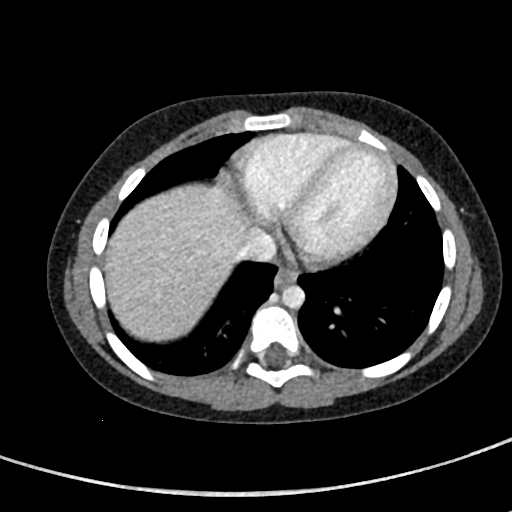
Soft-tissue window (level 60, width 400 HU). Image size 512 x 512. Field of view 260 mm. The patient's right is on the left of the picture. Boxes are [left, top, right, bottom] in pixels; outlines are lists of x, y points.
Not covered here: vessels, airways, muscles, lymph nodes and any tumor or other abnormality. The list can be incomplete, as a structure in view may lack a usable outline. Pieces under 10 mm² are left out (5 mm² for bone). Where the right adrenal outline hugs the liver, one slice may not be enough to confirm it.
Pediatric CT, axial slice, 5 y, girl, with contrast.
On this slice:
[{"structure": "liver", "location": ["outline 200,183 216,184 225,189 255,221 248,229 239,257 196,322 185,333 171,339 140,339 118,322 108,300 105,287 108,244 122,220 144,201 176,188"]},
{"structure": "right lung", "location": ["outline 248,263 269,264 276,268 271,280 271,291 252,313 239,346 218,367 209,370 177,367 173,364 175,356 168,360 167,366 153,367 137,357 121,338 120,331 129,340 158,355 180,348 204,325 237,272 with a hole 227,314 232,321 230,326 224,328 228,337 217,339 215,333", "outline 245,132 249,134 249,137 231,151 214,174 191,175 172,182 145,195 121,212 126,199 142,180 166,158 213,138"]},
{"structure": "heart", "location": ["outline 286,132 315,132 361,142 387,155 395,166 395,199 383,226 356,252 324,268 310,270 291,263 272,231 219,179 223,165 239,147 260,136"]},
{"structure": "spinal canal", "location": ["outline 273,343 278,343 283,346 288,354 287,361 281,367 270,366 265,361 265,351 267,347"]},
{"structure": "esophagus", "location": ["[277, 269, 295, 285]"]},
{"structure": "left lung", "location": ["outline 400,168 421,191 439,229 443,262 441,284 422,329 396,355 369,365 338,365 320,355 300,328 298,318 308,296 298,281 306,274 333,272 339,284 340,271 364,257 388,227 400,190 with a hole 410,208 413,212 404,229 401,223 with a hole 339,293 350,295 356,302 349,304 337,300 335,296 with a hole 334,303 340,305 350,323 331,313 with a hole 377,314 387,319 392,332 379,323 380,333 373,330 372,317 with a hole 330,321 346,329 350,336 348,342 336,329 333,332 327,330"]},
{"structure": "bones", "location": ["outline 94,269 99,271 103,281 105,299 101,305 98,305 95,302 90,290 90,273", "[93, 221, 107, 251]", "outline 111,335 116,337 129,352 145,367 149,374 147,377 144,377 134,371 120,358 110,344 109,337", "[120, 170, 143, 197]", "outline 281,114 285,115 288,118 288,122 285,125 279,127 267,129 250,129 245,125 246,121 251,117 274,116", "outline 252,364 255,364 268,372 280,371 297,365 305,366 309,371 306,374 291,377 280,385 273,385 252,375 248,371 248,368", "outline 269,307 280,308 291,318 297,339 297,347 294,350 288,349 277,341 270,343 258,351 252,348 252,329 256,315 261,310", "[360, 132, 381, 147]", "outline 404,354 407,356 407,360 403,365 391,373 378,377 371,377 368,376 365,372 368,368 376,366", "[418, 178, 439, 207]", "outline 445,289 449,292 448,303 438,324 434,328 432,328 430,326 430,318 432,311 440,293", "[444, 232, 455, 265]"]},
{"structure": "skin surface", "location": ["outline 295,91 353,92 381,98 414,113 446,141 475,187 499,245 501,296 487,335 457,370 433,387 390,407 336,419 280,424 199,421 151,411 112,394 98,384 74,357 58,328 48,297 46,271 50,243 76,186 122,131 160,108 206,96"]}]